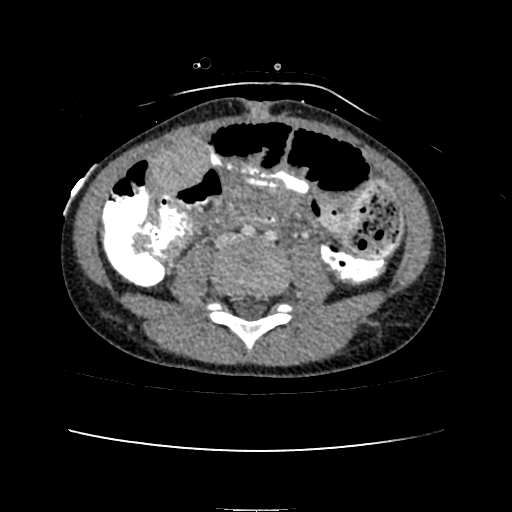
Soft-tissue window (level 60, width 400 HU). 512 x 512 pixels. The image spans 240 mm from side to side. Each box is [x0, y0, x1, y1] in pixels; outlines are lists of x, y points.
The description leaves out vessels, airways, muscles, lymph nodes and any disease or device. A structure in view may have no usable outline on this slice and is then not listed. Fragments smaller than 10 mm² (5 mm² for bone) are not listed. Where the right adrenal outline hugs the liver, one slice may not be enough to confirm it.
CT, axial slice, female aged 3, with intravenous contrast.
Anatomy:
- Small intestine: outline 247,120 280,120 343,138 366,154 372,165 371,175 342,203 310,195 307,211 289,223 276,227 239,225 199,231 177,256 170,261 162,261 147,246 153,227 147,182 152,155 189,134
- Large intestine: outline 140,160 149,162 145,182 149,195 151,228 145,246 163,265 165,272 163,279 152,286 138,285 123,277 113,267 106,255 102,235 104,206 113,184 129,166; outline 374,180 385,182 396,193 403,214 403,230 400,242 382,273 373,281 353,285 338,278 324,261 320,245 330,237 311,214 309,200 313,197 341,205
- Skeleton: outline 210,304 218,304 220,306 220,311 226,312 246,321 255,321 273,315 279,312 279,306 287,305 291,308 286,312 290,318 287,322 278,324 264,332 253,342 249,348 230,327 212,320 210,314 213,310 208,308
- Outer skin contour: outline 220,96 288,98 328,110 394,152 423,182 435,203 443,228 444,276 429,317 399,349 359,367 318,376 215,375 159,365 135,357 105,340 81,317 66,288 61,261 63,219 72,190 94,165 134,137 195,104